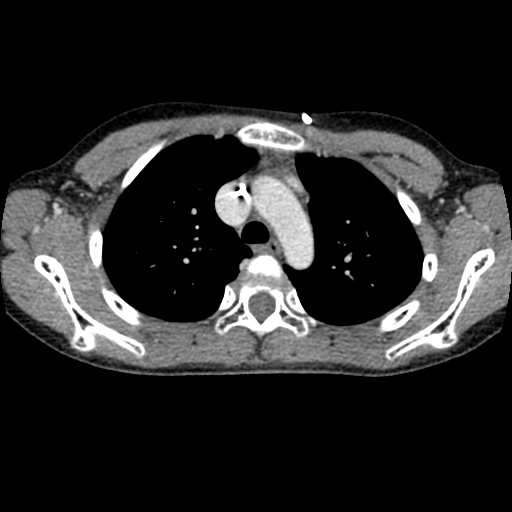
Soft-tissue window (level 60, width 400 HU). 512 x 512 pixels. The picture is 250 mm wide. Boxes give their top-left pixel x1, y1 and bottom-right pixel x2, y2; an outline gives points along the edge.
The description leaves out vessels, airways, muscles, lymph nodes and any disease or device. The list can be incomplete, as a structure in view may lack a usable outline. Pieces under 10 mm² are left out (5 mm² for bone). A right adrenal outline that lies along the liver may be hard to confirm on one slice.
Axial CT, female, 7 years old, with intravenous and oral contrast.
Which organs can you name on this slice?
Spinal canal, right lung, left lung and esophagus.
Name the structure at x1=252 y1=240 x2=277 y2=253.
Esophagus.
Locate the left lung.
Outline [303, 154, 346, 159, 359, 164, 396, 199, 413, 228, 423, 258, 419, 280, 403, 300, 376, 317, 348, 325, 317, 319, 305, 310, 285, 271, 286, 267, 305, 270, 315, 257, 314, 229, 308, 208, 310, 194, 296, 168, 296, 160].
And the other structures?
- Spinal canal: x1=249 y1=292 x2=274 y2=317
- Right lung: outline [199, 134, 216, 139, 230, 135, 257, 153, 255, 165, 223, 184, 214, 198, 219, 218, 232, 228, 234, 236, 250, 248, 252, 254, 241, 261, 237, 276, 225, 286, 219, 306, 211, 315, 193, 322, 172, 322, 142, 313, 119, 295, 102, 262, 103, 230, 116, 200, 146, 165, 171, 144]
- Bones: outline [39, 255, 52, 257, 61, 265, 67, 277, 74, 301, 86, 314, 106, 327, 141, 344, 144, 349, 143, 354, 130, 353, 125, 347, 98, 333, 92, 334, 94, 342, 92, 348, 87, 350, 77, 348, 72, 343, 76, 329, 72, 317, 63, 305, 60, 297, 56, 295, 55, 287, 34, 266, 34, 260]; x1=89 y1=231 x2=102 y2=266; outline [104, 289, 114, 293, 135, 311, 135, 318, 137, 323, 132, 325, 113, 311, 104, 297]; outline [159, 144, 161, 145, 160, 149, 129, 183, 123, 185, 122, 183, 126, 174, 137, 160, 151, 148]; outline [245, 285, 252, 288, 257, 286, 268, 288, 257, 289, 248, 298, 248, 309, 260, 327, 275, 311, 276, 301, 270, 291, 275, 289, 281, 292, 283, 302, 287, 306, 286, 296, 293, 289, 303, 310, 301, 312, 295, 310, 294, 313, 304, 319, 307, 325, 307, 332, 297, 335, 291, 329, 282, 326, 277, 326, 271, 330, 257, 330, 245, 325, 233, 325, 226, 331, 220, 333, 220, 322, 223, 321, 225, 315, 239, 302, 240, 290]; x1=220 y1=286 x2=235 y2=308; x1=238 y1=123 x2=303 y2=149; x1=248 y1=256 x2=279 y2=276; outline [412, 301, 417, 302, 417, 309, 402, 325, 392, 330, 385, 330, 382, 328, 383, 322, 388, 315]; outline [488, 248, 494, 253, 494, 261, 479, 276, 478, 282, 455, 319, 453, 332, 456, 336, 456, 341, 443, 348, 437, 348, 430, 342, 424, 342, 405, 351, 400, 357, 395, 359, 388, 358, 386, 353, 389, 349, 423, 330, 447, 311, 455, 301, 461, 277, 468, 260, 475, 253]; x1=398 y1=193 x2=420 y2=223; x1=423 y1=254 x2=437 y2=280
- Skin surface: outline [165, 101, 208, 102, 297, 112, 360, 110, 390, 114, 422, 128, 464, 160, 490, 170, 510, 208, 511, 232, 510, 302, 496, 332, 477, 348, 449, 361, 381, 377, 328, 374, 137, 375, 77, 361, 33, 337, 11, 317, 1, 301, 1, 209, 11, 187, 24, 174, 58, 159, 106, 120, 132, 108]